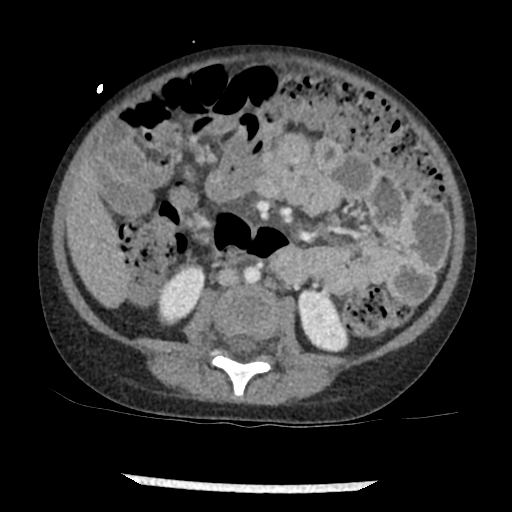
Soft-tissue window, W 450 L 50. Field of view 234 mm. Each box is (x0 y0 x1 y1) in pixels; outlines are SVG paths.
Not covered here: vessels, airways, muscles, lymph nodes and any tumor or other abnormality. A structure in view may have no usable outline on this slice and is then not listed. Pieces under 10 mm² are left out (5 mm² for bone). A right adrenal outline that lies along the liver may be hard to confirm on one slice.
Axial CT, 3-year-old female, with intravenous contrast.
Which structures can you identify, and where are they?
Liver: outline M86 159L93 184L114 231L126 276L125 296L112 309L100 303L86 288L74 267L68 247V203L76 174Z
Small intestine: outline M217 61H267L276 67L280 75L277 88L258 109V119L264 126L272 128L284 124L286 132H299L313 142L329 139L346 152L368 157L395 179L407 198L416 193L429 203L447 209L451 241L445 261L435 274L433 288L423 302L413 306L400 295L392 296L382 282L363 285L344 297H338L313 279L295 288L280 283L267 267L268 261L278 251L292 244L299 248L346 246L372 229V216L361 201L346 202L319 216L308 215L292 205L263 198L254 192L224 202L212 201L204 194V182L223 154L221 146L213 139L193 142L186 148L168 182L153 190L155 201L146 212L135 216L123 215L104 200L96 187L90 160L94 146L110 119L164 79Z
Large intestine: outline M187 163L194 167L198 181L197 204L184 215L191 239V258L163 281L152 306L134 307L126 301L128 274L114 225L123 218H137L151 212L172 179Z; outline M216 210L238 212L248 218L253 225L259 222L272 223L287 234L291 243L277 250L265 261L245 258L226 263L220 257L214 255L211 250V229Z; outline M302 70L345 78L375 90L396 104L443 172L449 190L448 202L437 204L421 192L408 191L378 162L359 151L345 149L333 139L289 121L266 125L260 117L261 109L275 95L285 74Z; outline M375 285L383 288L390 299L400 298L408 305L414 307L415 310L410 319L401 327L387 329L370 337H355L344 325L341 313L342 307L351 295Z
Right kidney: (157 266 204 326)
Left kidney: (298 288 349 352)
Skeleton: outline M218 355H221L241 364L262 361L267 363L270 367L267 371L258 372L251 376L246 382L243 392L240 395H237L234 392V385L228 373L223 368L212 363L213 359Z
Outer skin contour: outline M236 44L310 48L338 56L371 72L408 99L431 122L453 154L469 190L476 224V258L469 295L456 325L432 362L404 392L381 409L347 423L289 427L252 422L171 420L149 415L115 403L83 382L60 355L46 325L38 281L40 220L53 176L74 137L103 103L147 72L194 52Z